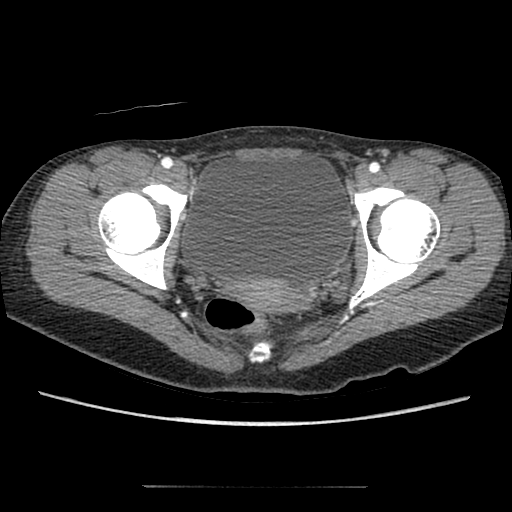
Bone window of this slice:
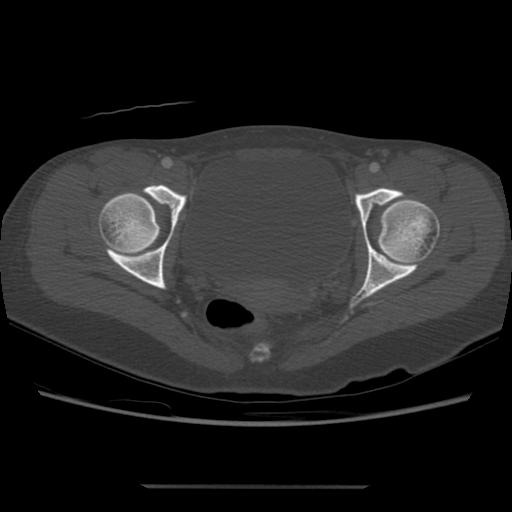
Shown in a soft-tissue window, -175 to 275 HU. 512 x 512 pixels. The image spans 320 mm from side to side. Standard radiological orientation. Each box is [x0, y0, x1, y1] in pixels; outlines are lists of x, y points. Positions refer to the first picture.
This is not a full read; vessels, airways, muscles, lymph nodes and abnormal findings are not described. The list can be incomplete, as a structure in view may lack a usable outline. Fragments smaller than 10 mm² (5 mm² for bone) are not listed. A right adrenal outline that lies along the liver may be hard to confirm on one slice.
Pediatric CT, axial slice, 15-year-old female, IV and oral contrast given.
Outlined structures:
Right proximal femur: outline 125,192 132,192 146,199 159,225 157,237 150,245 130,253 119,251 111,246 104,239 99,228 101,209 110,199
Urinary bladder: outline 303,153 317,154 332,165 349,200 351,250 341,269 301,289 275,277 225,281 187,265 181,252 183,229 196,184 208,164 227,157 282,162
Rectum: outline 215,296 234,298 254,308 265,316 267,320 267,328 264,331 255,333 234,333 212,327 205,321 203,311 206,302
Uterus and cervix: outline 261,280 277,280 294,290 304,291 314,287 316,291 315,301 311,307 305,310 268,313 236,295 212,291 210,289 214,284 235,284
Left proximal femur: outline 399,200 414,200 427,205 435,213 439,222 437,239 428,254 420,261 394,259 378,244 382,214 390,205
Other bones: outline 151,184 163,184 186,197 185,204 179,214 177,224 165,250 163,258 165,287 162,289 142,281 121,268 106,251 110,246 122,253 136,253 146,248 155,249 166,240 171,230 170,208 144,193 143,189; outline 259,344 267,345 269,348 269,352 267,357 263,361 254,361 252,359 252,353 254,348; outline 382,187 399,190 405,197 387,207 375,204 371,208 365,224 367,238 376,251 380,252 382,250 399,262 415,262 417,266 409,275 387,285 351,306 351,299 361,287 368,266 368,253 354,196 357,193
Skin surface: outline 242,126 301,126 363,138 428,142 463,152 486,166 499,181 510,213 510,297 497,329 444,363 425,371 394,371 330,393 297,396 203,393 172,387 89,357 10,316 1,297 1,218 22,186 41,166 70,150 103,142 168,140